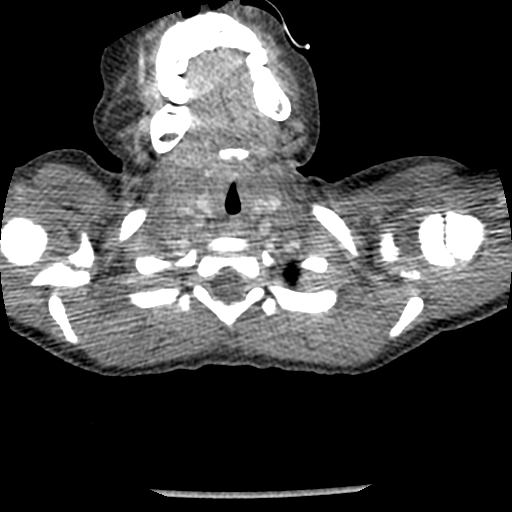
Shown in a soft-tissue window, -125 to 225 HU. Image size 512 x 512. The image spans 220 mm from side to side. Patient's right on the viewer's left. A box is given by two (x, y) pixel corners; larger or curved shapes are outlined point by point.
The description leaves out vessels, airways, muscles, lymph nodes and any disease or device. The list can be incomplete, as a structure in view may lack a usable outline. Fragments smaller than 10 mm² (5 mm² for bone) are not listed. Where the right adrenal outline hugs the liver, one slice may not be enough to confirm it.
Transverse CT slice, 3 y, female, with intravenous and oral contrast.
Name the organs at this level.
Spinal canal and left lung.
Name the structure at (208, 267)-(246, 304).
Spinal canal.
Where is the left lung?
At (285, 267)-(296, 281).
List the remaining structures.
Bones: (1, 218)-(47, 265); (32, 262)-(89, 286); outline (54, 294) (61, 301) (70, 328) (77, 338) (75, 342) (70, 341) (66, 338) (63, 330) (49, 311) (48, 303) (50, 298); (68, 234)-(93, 267); (119, 209)-(145, 240); (130, 289)-(178, 307); (136, 256)-(170, 275); (150, 104)-(199, 152); outline (208, 12) (225, 14) (255, 34) (266, 51) (267, 61) (262, 65) (271, 72) (290, 103) (290, 112) (285, 119) (275, 120) (261, 114) (255, 104) (254, 82) (245, 60) (250, 53) (236, 47) (220, 45) (188, 59) (185, 70) (178, 75) (187, 80) (187, 88) (196, 89) (197, 92) (183, 103) (173, 102) (154, 85) (157, 82) (156, 55) (165, 32) (178, 22); (176, 250)-(196, 266); (179, 295)-(189, 310); outline (197, 285) (202, 287) (214, 301) (219, 301) (226, 306) (230, 306) (235, 303) (243, 301) (248, 293) (255, 287) (261, 288) (263, 294) (259, 299) (250, 304) (230, 324) (228, 324) (220, 319) (211, 309) (194, 295) (194, 288); (197, 256)-(259, 277); (209, 237)-(246, 252); (219, 148)-(248, 159); (262, 251)-(273, 265); (262, 298)-(275, 314); (270, 286)-(335, 313); (302, 256)-(327, 272); outline (314, 206) (321, 206) (331, 210) (343, 221) (349, 230) (349, 234) (352, 238) (356, 252) (355, 255) (343, 246) (341, 242) (317, 219) (313, 213); (381, 234)-(397, 261); (390, 297)-(423, 335); (401, 271)-(419, 279); outline (450, 211) (475, 218) (482, 225) (483, 239) (468, 260) (455, 258) (455, 263) (448, 267) (430, 263) (426, 259) (421, 248) (419, 230) (424, 220) (432, 214) (439, 214) (443, 219) (442, 223) (445, 225) (447, 223) (445, 219) (447, 212)
Skin surface: outline (232, 0) (241, 0) (244, 4) (244, 1) (252, 1) (275, 16) (291, 33) (310, 65) (319, 100) (319, 135) (312, 158) (312, 166) (317, 173) (339, 177) (388, 160) (431, 155) (486, 170) (497, 179) (510, 206) (510, 300) (505, 305) (492, 315) (441, 334) (377, 369) (349, 375) (210, 366) (142, 376) (108, 376) (59, 359) (13, 327) (1, 305) (0, 229) (1, 206) (16, 173) (28, 161) (47, 152) (62, 149) (91, 151) (96, 148) (94, 113) (100, 92) (101, 63) (113, 44) (159, 19) (192, 12) (217, 1) (221, 1) (220, 6)